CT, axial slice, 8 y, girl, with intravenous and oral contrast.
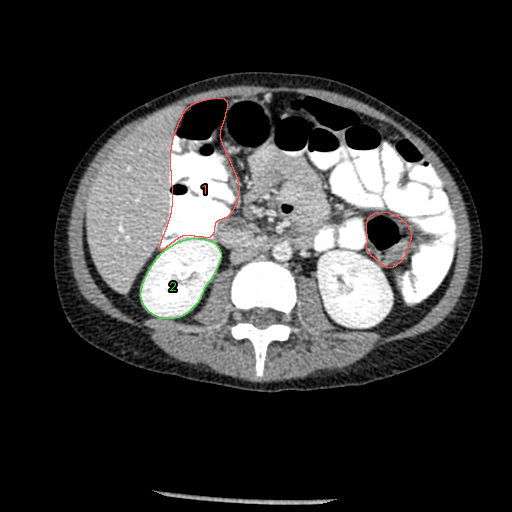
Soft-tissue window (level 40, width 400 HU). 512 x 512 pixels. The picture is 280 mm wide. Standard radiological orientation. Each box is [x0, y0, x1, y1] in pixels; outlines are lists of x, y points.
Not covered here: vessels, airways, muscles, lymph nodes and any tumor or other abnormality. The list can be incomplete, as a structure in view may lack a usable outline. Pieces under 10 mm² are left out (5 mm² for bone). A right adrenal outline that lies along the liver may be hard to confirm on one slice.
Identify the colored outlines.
1: large intestine
2: right kidney
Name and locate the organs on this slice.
| Structure | Location |
|---|---|
| Liver | outline 174,105 180,105 181,109 173,124 169,144 167,216 127,291 119,291 103,275 92,253 88,227 92,183 108,155 130,132 155,113 |
| Stomach | [227, 101, 271, 146] |
| Duodenum | [215, 217, 254, 247] |
| Small intestine | outline 295,94 314,96 389,122 408,135 429,160 453,212 456,249 442,280 422,304 408,308 392,277 393,271 405,262 414,243 412,225 401,213 387,208 367,211 362,219 364,248 361,250 337,245 319,254 303,254 294,248 290,240 286,218 256,195 248,168 248,154 271,137 280,115 |
| Large intestine | outline 209,98 227,101 220,138 238,181 237,202 227,217 215,223 210,237 183,235 160,250 172,205 172,138 184,110; [366, 212, 411, 267] |
| Right kidney | outline 190,238 210,240 218,246 221,257 217,268 198,302 187,313 174,318 158,317 149,312 142,303 140,291 144,278 160,253 173,244 |
| Left kidney | outline 339,249 351,250 374,262 389,284 393,295 391,308 379,323 371,327 347,327 333,320 326,312 318,288 317,264 322,254 |
| Bones | outline 253,262 276,264 290,274 294,283 296,300 289,311 285,312 270,306 258,305 244,309 237,307 232,301 234,279 244,267; outline 242,323 250,324 259,330 265,330 274,324 283,325 289,329 288,336 285,340 274,339 268,342 265,357 263,360 263,369 261,375 257,374 256,354 252,341 248,337 236,339 232,334 232,329 |
| Skin surface | outline 239,72 303,74 356,88 416,124 454,163 477,212 482,246 481,274 475,301 465,324 454,341 436,358 403,373 360,385 301,391 250,391 130,365 91,345 71,326 58,296 53,246 62,196 79,161 110,125 134,108 182,86 |